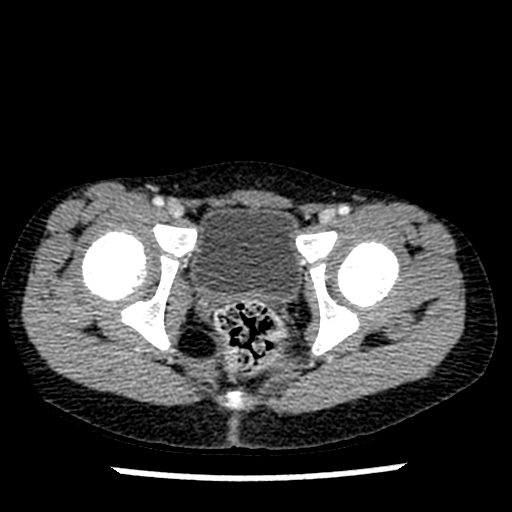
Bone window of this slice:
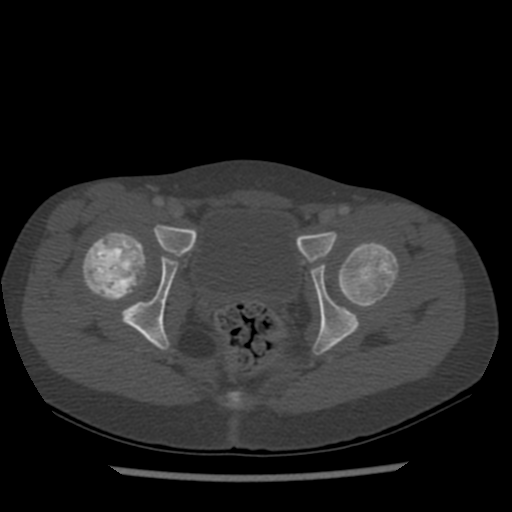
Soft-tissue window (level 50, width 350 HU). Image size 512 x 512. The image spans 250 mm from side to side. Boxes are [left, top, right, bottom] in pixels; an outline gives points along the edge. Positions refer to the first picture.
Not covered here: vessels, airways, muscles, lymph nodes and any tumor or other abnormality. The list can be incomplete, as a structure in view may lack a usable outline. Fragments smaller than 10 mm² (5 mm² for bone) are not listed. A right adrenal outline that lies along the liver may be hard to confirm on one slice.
Axial CT image, male aged 6, IV and oral contrast given.
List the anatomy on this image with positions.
[{"structure": "right proximal femur", "location": ["outline 116,233 123,234 139,244 146,259 147,272 139,287 131,293 120,296 104,296 85,285 84,257 87,249 100,237"]},
{"structure": "urinary bladder", "location": ["outline 237,210 270,212 295,226 296,280 288,295 210,298 199,288 194,276 194,261 204,221"]},
{"structure": "rectum", "location": ["outline 242,298 258,300 272,310 278,322 279,342 275,353 267,363 254,370 235,372 222,365 212,353 210,325 220,307"]},
{"structure": "left proximal femur", "location": ["outline 366,244 381,246 390,253 395,264 396,278 390,291 383,297 371,303 358,303 352,300 342,287 340,271 352,252 358,246"]},
{"structure": "other bones", "location": ["outline 161,256 178,262 163,312 163,328 169,342 167,349 164,350 155,346 137,330 121,320 122,310 138,301 147,302 156,294 161,277", "[153, 224, 196, 257]", "[228, 392, 240, 405]", "[296, 231, 337, 262]", "outline 320,264 325,264 323,274 327,294 337,305 343,306 354,313 358,319 359,325 354,332 330,349 317,355 312,351 312,348 319,331 320,309 310,270"]},
{"structure": "outer skin contour", "location": ["outline 237,160 282,164 344,184 393,194 457,227 477,252 495,303 495,342 480,375 451,398 389,428 329,445 283,451 185,449 137,441 94,427 51,404 38,389 24,363 1,300 1,270 31,216 52,196 79,184 107,178 168,174"]}]